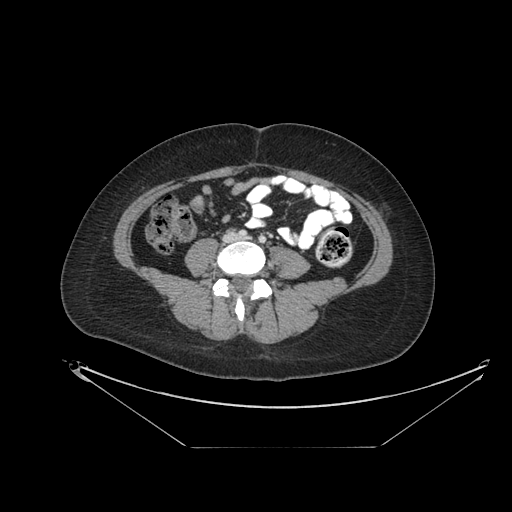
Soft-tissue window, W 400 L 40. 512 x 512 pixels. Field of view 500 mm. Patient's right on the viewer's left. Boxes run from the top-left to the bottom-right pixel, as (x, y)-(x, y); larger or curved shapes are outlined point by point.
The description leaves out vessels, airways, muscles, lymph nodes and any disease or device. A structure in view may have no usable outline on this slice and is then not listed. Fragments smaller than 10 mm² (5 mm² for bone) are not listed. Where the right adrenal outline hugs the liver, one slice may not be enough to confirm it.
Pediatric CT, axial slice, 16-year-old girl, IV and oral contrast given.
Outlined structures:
- Small intestine: (188, 195)-(208, 216); (202, 184)-(211, 193); (222, 214)-(231, 223); outline (277, 174) (287, 175) (307, 186) (316, 184) (336, 191) (350, 204) (349, 210) (353, 215) (351, 223) (334, 223) (325, 227) (315, 236) (307, 250) (288, 244) (278, 233) (278, 229) (287, 227) (296, 235) (307, 214) (318, 209) (327, 211) (330, 209) (328, 204) (316, 204) (312, 197) (306, 197) (303, 191) (295, 194) (288, 192) (282, 183) (269, 185) (268, 192) (260, 200) (261, 204) (272, 211) (270, 215) (261, 218) (267, 225) (247, 228) (244, 224) (252, 216) (253, 211) (245, 196) (257, 184) (235, 196) (232, 193) (233, 186) (226, 184) (226, 179) (233, 177) (246, 182) (255, 177) (270, 177); about 41.2 cm² on this slice
- Large intestine: (145, 194)-(201, 255); (315, 225)-(352, 268); about 33.0 cm² on this slice
- Skeleton: (212, 278)-(228, 296); (218, 242)-(265, 274); (235, 299)-(244, 320); (251, 279)-(271, 299)
- Outer skin contour: outline (284, 122) (322, 128) (357, 144) (397, 179) (417, 210) (431, 244) (435, 287) (427, 322) (403, 354) (373, 367) (320, 377) (284, 381) (221, 379) (192, 373) (123, 345) (92, 337) (72, 323) (60, 295) (60, 277) (66, 254) (92, 201) (128, 163) (153, 146) (196, 128) (226, 123) (262, 127)